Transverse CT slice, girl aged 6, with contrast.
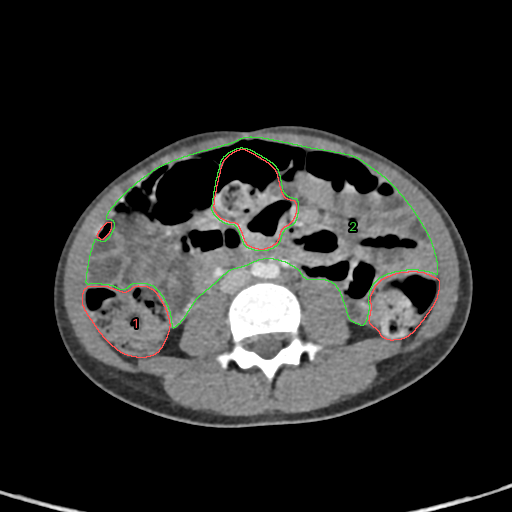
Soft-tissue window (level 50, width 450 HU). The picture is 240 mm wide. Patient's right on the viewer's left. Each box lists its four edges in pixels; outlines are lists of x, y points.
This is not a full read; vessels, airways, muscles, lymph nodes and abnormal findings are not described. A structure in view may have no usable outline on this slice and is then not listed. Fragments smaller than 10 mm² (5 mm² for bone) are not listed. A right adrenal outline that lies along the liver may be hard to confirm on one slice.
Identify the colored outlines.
1: large bowel
2: small bowel
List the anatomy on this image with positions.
The large bowel is at outline (138, 285) (147, 286) (157, 293) (165, 306) (170, 323) (162, 347) (155, 354) (146, 357) (127, 355) (112, 346) (98, 331) (82, 305) (82, 293) (87, 286) (108, 286) (125, 292); left=96, top=222, right=111, bottom=239; outline (239, 149) (245, 149) (268, 162) (277, 173) (283, 195) (296, 203) (293, 220) (281, 230) (277, 242) (264, 249) (247, 245) (238, 225) (220, 218) (214, 211) (214, 196) (222, 162); outline (408, 271) (424, 272) (437, 278) (439, 280) (437, 298) (412, 333) (401, 339) (386, 339) (369, 323) (370, 295) (381, 279). The small bowel is at outline (250, 136) (349, 154) (376, 170) (404, 197) (425, 228) (436, 256) (437, 274) (407, 269) (380, 277) (369, 291) (369, 310) (363, 325) (349, 319) (340, 292) (333, 283) (324, 279) (306, 279) (293, 266) (272, 258) (259, 259) (229, 270) (195, 300) (173, 328) (168, 307) (152, 285) (133, 283) (119, 289) (108, 284) (85, 282) (94, 239) (104, 241) (110, 235) (114, 223) (106, 219) (106, 215) (130, 187) (172, 160) with a hole (241, 147) (271, 162) (278, 170) (283, 192) (298, 202) (295, 221) (284, 229) (279, 242) (267, 250) (247, 247) (237, 227) (220, 220) (211, 209) (220, 162) (229, 152). Bone: outline (296, 338) (304, 346) (311, 344) (318, 347) (313, 354) (313, 358) (311, 359) (309, 352) (304, 350) (299, 355) (299, 362) (297, 364) (280, 364) (270, 378) (257, 365) (243, 368) (234, 359) (230, 358) (227, 360) (224, 367) (218, 359) (220, 356) (225, 354) (229, 355) (232, 353) (236, 346) (239, 345) (246, 351) (252, 351) (262, 359) (270, 360) (275, 357) (281, 350) (289, 346); outline (257, 284) (282, 286) (295, 297) (300, 313) (300, 320) (295, 333) (290, 331) (258, 333) (244, 337) (237, 342) (234, 340) (229, 322) (232, 302) (242, 290). Body surface (skin): outline (285, 126) (328, 132) (390, 160) (425, 186) (445, 209) (465, 247) (472, 286) (467, 320) (451, 350) (429, 372) (393, 395) (351, 413) (304, 423) (201, 426) (144, 411) (103, 390) (84, 374) (69, 354) (60, 335) (54, 309) (58, 261) (79, 217) (116, 178) (174, 142) (213, 132) (250, 136).